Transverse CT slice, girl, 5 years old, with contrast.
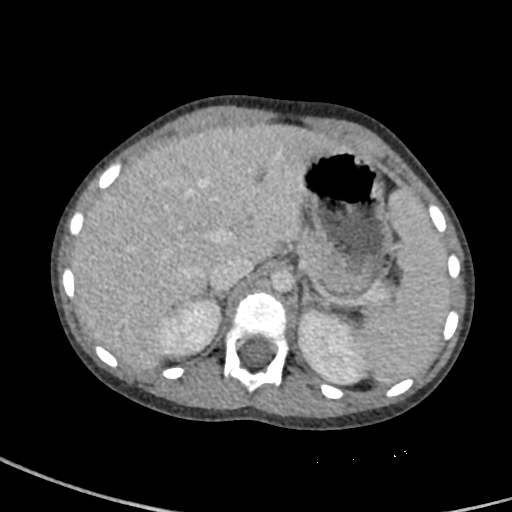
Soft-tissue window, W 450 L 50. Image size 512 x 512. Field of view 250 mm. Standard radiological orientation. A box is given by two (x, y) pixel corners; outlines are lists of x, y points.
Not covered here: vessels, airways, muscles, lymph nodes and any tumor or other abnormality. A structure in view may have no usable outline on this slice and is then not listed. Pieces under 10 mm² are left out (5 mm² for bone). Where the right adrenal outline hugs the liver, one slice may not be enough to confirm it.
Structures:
| Organ or tissue | Where |
|---|---|
| Liver | outline (266, 124) (303, 128) (347, 148) (317, 153) (301, 168) (300, 227) (295, 238) (279, 243) (267, 258) (258, 263) (243, 256) (233, 256) (215, 264) (209, 272) (203, 294) (175, 305) (157, 321) (150, 339) (150, 348) (158, 358) (153, 367) (134, 367) (99, 345) (86, 332) (78, 317) (73, 275) (76, 241) (90, 209) (131, 165) (156, 148) (199, 132); 83.4 cm² |
| Right kidney | outline (204, 299) (215, 302) (221, 311) (219, 325) (211, 341) (201, 350) (186, 357) (169, 357) (155, 352) (152, 348) (152, 337) (162, 317) (182, 304); 7.2 cm² |
| Right adrenal gland | (207, 291)-(225, 299) |
| Spinal canal | outline (253, 338) (260, 338) (264, 340) (270, 347) (271, 354) (269, 359) (262, 365) (250, 365) (245, 362) (242, 358) (242, 346) (248, 340) |
| Pancreas | outline (304, 228) (310, 228) (315, 232) (334, 261) (348, 275) (356, 278) (376, 278) (393, 283) (395, 285) (393, 300) (375, 312) (363, 315) (360, 309) (374, 293) (372, 290) (354, 298) (342, 298) (327, 290) (310, 271) (298, 252) (297, 240); 7.4 cm² |
| Left kidney | outline (310, 309) (336, 316) (356, 327) (367, 363) (367, 372) (362, 378) (350, 384) (334, 383) (320, 376) (309, 365) (299, 346) (298, 326) (300, 316); 9.4 cm² |
| Stomach | outline (338, 150) (353, 152) (367, 160) (382, 184) (391, 243) (375, 269) (365, 275) (349, 273) (332, 255) (314, 225) (311, 201) (301, 181) (303, 168) (311, 159); 19.2 cm² |
| Left adrenal gland | (302, 292)-(328, 308) |
| Spleen | outline (401, 189) (410, 191) (419, 199) (443, 243) (449, 306) (432, 361) (411, 377) (383, 383) (376, 380) (370, 371) (361, 328) (367, 318) (395, 301) (402, 282) (398, 255) (403, 244) (393, 227) (389, 209) (391, 194); 24.1 cm² |
| Bones | (63, 271)-(73, 295); (70, 214)-(82, 233); (97, 348)-(116, 365); (100, 165)-(119, 187); (164, 368)-(181, 378); outline (257, 293) (268, 294) (281, 305) (285, 316) (282, 336) (286, 351) (279, 382) (262, 383) (250, 389) (236, 377) (225, 373) (224, 367) (228, 335) (235, 325) (238, 307) (246, 297) with a hole (245, 332) (260, 332) (270, 336) (276, 342) (277, 354) (265, 372) (253, 375) (240, 367) (235, 352) (235, 342); (322, 385)-(341, 397); (388, 380)-(411, 395); (430, 207)-(445, 230); (444, 312)-(457, 337); (448, 256)-(459, 276) |
| Skin surface | outline (229, 94) (328, 102) (366, 114) (406, 145) (453, 209) (472, 260) (472, 318) (463, 346) (447, 374) (425, 398) (403, 413) (370, 425) (323, 430) (292, 429) (246, 420) (185, 419) (141, 405) (107, 386) (88, 369) (68, 340) (56, 309) (50, 277) (54, 235) (68, 200) (87, 173) (107, 153) (152, 120) (188, 102) |